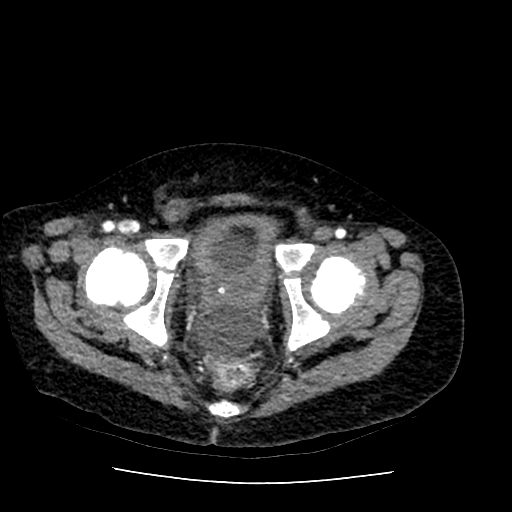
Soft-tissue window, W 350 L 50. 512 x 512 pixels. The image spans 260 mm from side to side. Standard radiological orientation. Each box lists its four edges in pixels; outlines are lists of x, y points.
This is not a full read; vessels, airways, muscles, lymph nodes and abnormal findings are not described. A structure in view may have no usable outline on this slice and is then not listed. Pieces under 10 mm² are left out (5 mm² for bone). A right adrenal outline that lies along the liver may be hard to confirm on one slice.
CT, axial slice, 4-year-old male, contrast-enhanced.
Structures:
| Organ or tissue | Where |
|---|---|
| Urinary bladder | outline (242, 211) (265, 213) (277, 222) (270, 285) (262, 299) (253, 306) (200, 302) (191, 260) (194, 233) (202, 222) (212, 216) with a hole (234, 225) (253, 228) (258, 233) (259, 243) (254, 259) (248, 266) (229, 269) (214, 260) (212, 247) (217, 238) |
| Rectum | left=207, top=355, right=260, bottom=397 |
| Right proximal femur | outline (109, 247) (120, 248) (135, 254) (145, 263) (148, 278) (147, 287) (141, 298) (131, 305) (111, 306) (97, 303) (91, 300) (87, 293) (86, 272) (96, 256) |
| Left proximal femur | left=311, top=256, right=364, bottom=312 |
| Other bones | outline (159, 271) (166, 274) (173, 274) (163, 312) (163, 323) (167, 337) (162, 345) (158, 345) (139, 334) (128, 327) (124, 321) (124, 318) (128, 314) (141, 306) (146, 305) (152, 299) (155, 293) (157, 273); left=145, top=239, right=187, bottom=269; left=210, top=402, right=238, bottom=416; left=276, top=243, right=314, bottom=272; outline (295, 278) (299, 278) (300, 280) (301, 294) (304, 301) (320, 316) (322, 320) (327, 322) (329, 329) (324, 335) (295, 349) (290, 349) (288, 342) (292, 331) (293, 316) (290, 298) (284, 284) (284, 280) |
| Skin surface | outline (204, 143) (258, 145) (319, 162) (368, 188) (442, 242) (455, 263) (461, 284) (463, 344) (453, 376) (435, 396) (410, 413) (362, 429) (280, 447) (230, 449) (187, 445) (128, 431) (40, 389) (22, 358) (1, 300) (1, 218) (22, 206) (76, 194) (152, 154) |